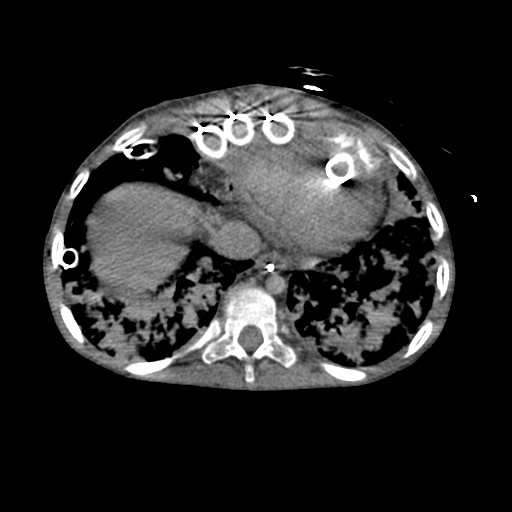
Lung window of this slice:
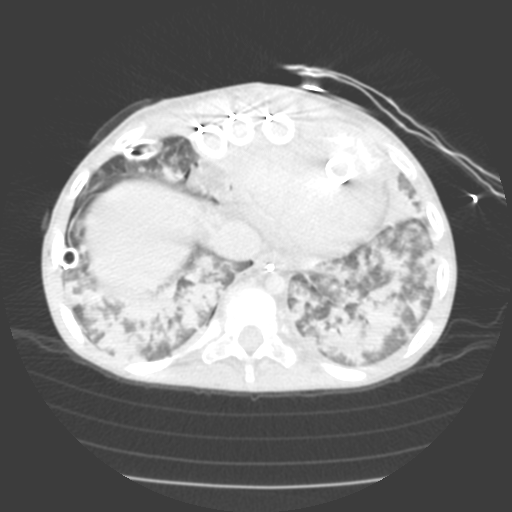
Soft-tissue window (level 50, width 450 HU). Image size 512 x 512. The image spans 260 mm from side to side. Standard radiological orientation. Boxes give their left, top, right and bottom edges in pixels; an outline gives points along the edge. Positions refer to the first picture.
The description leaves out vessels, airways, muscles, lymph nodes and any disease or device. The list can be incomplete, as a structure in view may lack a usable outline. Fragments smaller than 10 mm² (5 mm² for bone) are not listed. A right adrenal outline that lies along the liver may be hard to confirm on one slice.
CT, axial slice, male aged 6, IV contrast given.
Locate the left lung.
Outline (400, 173) (413, 184) (429, 222) (435, 246) (433, 304) (407, 345) (390, 359) (372, 366) (338, 365) (323, 358) (294, 327) (284, 303) (287, 272) (309, 268) (321, 257) (345, 248) (380, 220) (392, 221) (407, 215) (412, 206) (397, 186) (396, 179) with a hole (371, 309) (383, 309) (389, 314) (390, 323) (383, 330) (375, 330) (369, 323) (367, 314).
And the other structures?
- Spinal canal: outline (246, 326) (255, 326) (261, 333) (261, 343) (253, 350) (248, 350) (244, 348) (238, 340) (241, 332)
- Right lung: outline (171, 134) (186, 138) (198, 156) (197, 166) (191, 171) (187, 186) (199, 197) (173, 188) (172, 184) (179, 180) (182, 174) (166, 166) (153, 179) (123, 181) (103, 193) (92, 205) (83, 221) (84, 242) (78, 248) (66, 246) (64, 232) (70, 211) (92, 172) (116, 154) (122, 154) (129, 160) (146, 160) (158, 151) (160, 139); outline (74, 304) (80, 304) (83, 306) (86, 315) (92, 321) (90, 327) (99, 334) (100, 337) (95, 343) (88, 339) (84, 333) (83, 328) (76, 320) (72, 311) (72, 306); outline (183, 330) (192, 330) (193, 332) (187, 340) (176, 347) (169, 355) (149, 361) (141, 354) (140, 351) (142, 348) (148, 344) (155, 346) (162, 341) (167, 341) (171, 345) (175, 344) (178, 341) (177, 335); left=177, top=278, right=190, bottom=288; outline (196, 242) (200, 243) (217, 255) (230, 261) (245, 261) (247, 263) (247, 267) (242, 271) (236, 273) (232, 282) (226, 287) (224, 287) (219, 281) (215, 280) (216, 278) (219, 278) (222, 275) (222, 273) (217, 267) (215, 267) (212, 256) (203, 252) (193, 252) (192, 247); left=200, top=308, right=215, bottom=324
- Heart: outline (275, 110) (349, 125) (364, 132) (378, 153) (383, 174) (379, 217) (361, 240) (328, 257) (295, 259) (249, 231) (224, 164) (205, 157) (194, 142) (198, 128) (223, 116)
- Esophagus: outline (269, 251) (275, 252) (283, 258) (285, 261) (285, 268) (281, 272) (276, 274) (263, 275) (257, 271) (255, 263) (260, 254)
- Liver: outline (125, 182) (154, 182) (195, 200) (205, 210) (201, 230) (179, 269) (154, 292) (139, 295) (127, 295) (107, 287) (89, 270) (91, 259) (86, 220) (101, 195)
- Bones: left=52, top=232, right=64, bottom=267; left=61, top=305, right=83, bottom=342; left=70, top=172, right=87, bottom=197; left=113, top=127, right=143, bottom=150; outline (170, 358) (170, 362) (165, 367) (148, 374) (135, 374) (126, 369) (129, 365) (134, 363) (156, 362); outline (214, 321) (217, 321) (218, 323) (220, 330) (219, 332) (201, 346) (195, 347) (187, 351) (202, 337); outline (244, 288) (255, 288) (272, 299) (275, 308) (275, 335) (292, 350) (295, 356) (294, 361) (288, 366) (284, 361) (268, 355) (257, 358) (253, 362) (252, 381) (246, 377) (244, 368) (247, 362) (245, 359) (229, 354) (215, 358) (208, 363) (202, 356) (206, 348) (226, 332) (225, 324) (228, 318) (226, 307) (232, 297) with a hole (246, 325) (256, 326) (264, 339) (251, 356) (237, 342) (240, 331); outline (323, 364) (329, 364) (341, 368) (357, 370) (365, 375) (359, 380) (342, 380) (330, 374) (325, 369); left=388, top=146, right=415, bottom=176; left=406, top=322, right=432, bottom=356; left=426, top=204, right=443, bottom=237; left=437, top=261, right=449, bottom=296
- Skin surface: outline (247, 84) (302, 88) (356, 107) (387, 128) (402, 143) (429, 182) (451, 239) (453, 292) (445, 322) (436, 339) (417, 359) (398, 371) (360, 385) (312, 389) (240, 390) (161, 383) (126, 377) (102, 367) (75, 350) (60, 332) (46, 294) (44, 248) (58, 204) (84, 162) (114, 130) (144, 108) (175, 98)